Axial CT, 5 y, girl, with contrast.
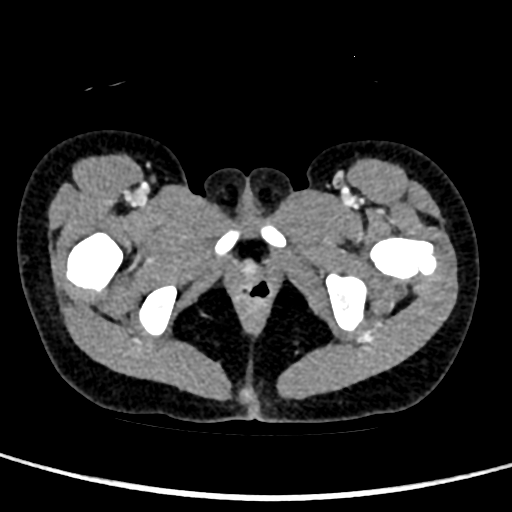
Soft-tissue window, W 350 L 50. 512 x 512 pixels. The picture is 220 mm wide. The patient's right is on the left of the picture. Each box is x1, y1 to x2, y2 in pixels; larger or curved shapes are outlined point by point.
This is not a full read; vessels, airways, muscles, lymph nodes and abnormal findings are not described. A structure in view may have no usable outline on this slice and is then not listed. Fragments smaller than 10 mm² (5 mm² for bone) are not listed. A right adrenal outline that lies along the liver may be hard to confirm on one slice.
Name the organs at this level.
Right proximal femur, rectum and left proximal femur.
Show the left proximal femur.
At x1=370 y1=237 x2=436 y2=278.
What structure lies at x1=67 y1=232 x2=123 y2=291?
Right proximal femur.
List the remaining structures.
- Rectum: x1=234 y1=277 x2=272 y2=327
- Other bones: x1=139 y1=286 x2=176 y2=334; x1=215 y1=231 x2=238 y2=254; x1=261 y1=226 x2=285 y2=246; x1=326 y1=274 x2=366 y2=330
- Skin surface: outline [99, 129, 136, 132, 160, 142, 196, 181, 226, 169, 268, 168, 298, 177, 321, 152, 353, 140, 390, 140, 426, 155, 442, 169, 460, 193, 473, 224, 479, 256, 478, 290, 472, 318, 462, 345, 443, 378, 424, 398, 405, 409, 330, 424, 189, 423, 113, 411, 78, 393, 52, 364, 32, 319, 19, 275, 16, 230, 22, 195, 39, 160, 66, 138]